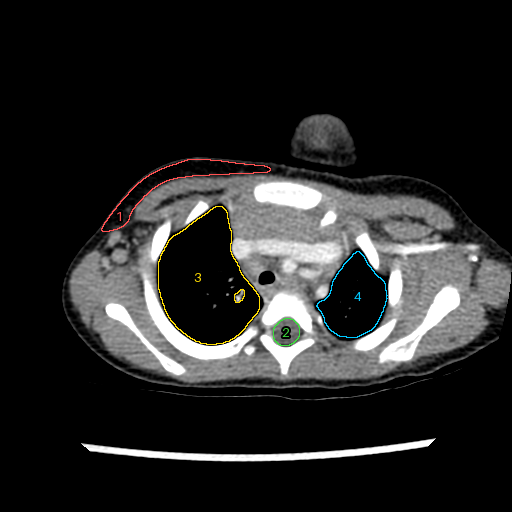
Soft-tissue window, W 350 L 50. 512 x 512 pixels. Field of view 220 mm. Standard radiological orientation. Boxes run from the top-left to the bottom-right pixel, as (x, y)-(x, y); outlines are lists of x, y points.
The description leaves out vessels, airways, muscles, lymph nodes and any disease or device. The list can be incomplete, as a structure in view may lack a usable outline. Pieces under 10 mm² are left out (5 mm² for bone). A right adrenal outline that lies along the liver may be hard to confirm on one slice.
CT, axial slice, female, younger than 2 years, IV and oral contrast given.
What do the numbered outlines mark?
1: right breast
2: vertebral canal
3: right lung
4: left lung
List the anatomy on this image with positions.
Right breast: outline (187, 159) (210, 159) (264, 165) (269, 167) (270, 170) (253, 173) (193, 175) (167, 180) (153, 188) (143, 197) (132, 210) (128, 221) (123, 226) (109, 231) (101, 230) (112, 211) (138, 182) (161, 168); area 5.0 cm²
Right lung: outline (215, 206) (222, 206) (227, 212) (231, 230) (230, 250) (241, 273) (259, 296) (259, 309) (234, 338) (223, 343) (206, 344) (187, 336) (168, 317) (158, 289) (158, 261) (173, 235); area 17.4 cm²
Esophagus: (254, 282)-(277, 297)
Vertebral canal: (273, 318)-(299, 345)
Left breast: outline (309, 171) (352, 181) (366, 180) (377, 176) (393, 176) (427, 182) (437, 186) (454, 200) (471, 222) (473, 229) (467, 229) (457, 222) (444, 206) (435, 199) (410, 195) (349, 193) (310, 178) (306, 174); area 4.7 cm²
Left lung: outline (356, 251) (364, 256) (374, 272) (384, 281) (387, 298) (383, 311) (371, 330) (357, 337) (339, 336) (328, 328) (316, 305) (329, 294) (336, 274); area 7.3 cm²
Bone: outline (110, 303) (116, 303) (122, 306) (143, 337) (161, 354) (180, 365) (184, 371) (180, 374) (176, 374) (167, 370) (162, 365) (155, 354) (127, 325) (118, 319) (115, 319) (108, 315) (105, 308); outline (146, 280) (151, 286) (159, 307) (168, 321) (182, 335) (197, 344) (204, 346) (218, 346) (235, 340) (249, 329) (255, 330) (255, 333) (236, 353) (227, 357) (201, 359) (189, 355) (172, 344) (153, 320) (147, 307); (150, 223)-(169, 259); (186, 201)-(207, 222); (254, 182)-(321, 208); outline (263, 335) (269, 336) (276, 345) (283, 348) (292, 346) (298, 342) (307, 339) (312, 340) (313, 343) (296, 354) (290, 361) (287, 371) (283, 373) (281, 370) (281, 365) (278, 360) (262, 342) (260, 338); outline (280, 293) (286, 294) (288, 296) (294, 296) (301, 301) (306, 312) (311, 318) (311, 328) (309, 331) (305, 330) (294, 318) (289, 315) (281, 317) (270, 325) (264, 323) (262, 317) (268, 308) (268, 305) (274, 297); (321, 211)-(335, 226); (357, 320)-(394, 350); (358, 235)-(378, 267); outline (446, 287) (454, 288) (456, 290) (459, 296) (458, 305) (450, 310) (420, 337) (413, 354) (409, 359) (386, 359) (381, 361) (380, 355) (388, 346) (408, 336) (421, 325) (433, 303) (434, 298); (388, 270)-(401, 304)
Body surface (skin): outline (194, 156) (273, 161) (316, 171) (330, 170) (347, 177) (385, 172) (419, 178) (438, 186) (488, 234) (510, 248) (511, 282) (507, 300) (510, 306) (499, 330) (482, 349) (452, 365) (419, 377) (353, 389) (188, 389) (142, 381) (119, 371) (101, 359) (68, 320) (62, 299) (66, 273) (84, 243) (135, 182) (159, 166); outline (314, 114) (333, 116) (346, 125) (355, 139) (361, 159) (359, 163) (348, 169) (329, 167) (323, 164) (307, 163) (286, 154) (286, 145) (296, 125)